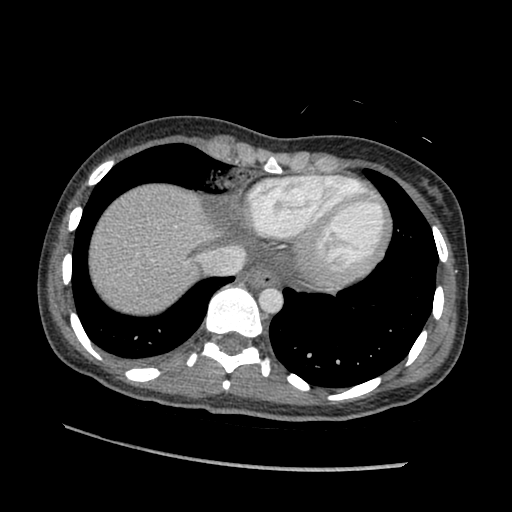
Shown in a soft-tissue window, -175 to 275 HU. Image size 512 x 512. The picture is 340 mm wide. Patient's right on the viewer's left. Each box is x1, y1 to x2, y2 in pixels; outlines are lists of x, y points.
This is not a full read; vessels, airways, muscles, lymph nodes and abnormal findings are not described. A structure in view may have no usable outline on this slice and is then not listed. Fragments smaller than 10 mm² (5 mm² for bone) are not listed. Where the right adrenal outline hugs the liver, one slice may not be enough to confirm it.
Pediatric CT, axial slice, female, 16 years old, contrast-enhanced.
Outlined structures:
Right lung: outline [176, 143, 197, 148, 220, 162, 220, 167, 209, 174, 201, 189, 148, 182, 116, 197, 102, 212, 91, 233, 87, 249, 91, 284, 99, 298, 112, 310, 129, 316, 151, 317, 164, 312, 201, 280, 219, 277, 229, 281, 211, 295, 201, 323, 182, 343, 157, 355, 121, 357, 94, 343, 78, 316, 72, 291, 72, 252, 76, 229, 93, 189, 116, 164, 148, 148]
Liver: outline [151, 183, 184, 188, 220, 205, 228, 220, 228, 229, 223, 236, 230, 242, 241, 244, 245, 255, 236, 272, 203, 275, 161, 310, 151, 314, 130, 314, 109, 306, 96, 290, 88, 265, 90, 244, 96, 225, 108, 206, 129, 190]
Spinal canal: outline [226, 332, 237, 332, 243, 338, 244, 345, 238, 353, 227, 353, 220, 348, 220, 337]
Heart: outline [274, 174, 344, 174, 371, 185, 385, 201, 392, 220, 389, 240, 374, 267, 362, 278, 336, 291, 326, 292, 302, 285, 296, 277, 292, 244, 257, 236, 243, 217, 242, 202, 246, 191, 257, 180]
Esophagus: outline [261, 267, 272, 268, 278, 273, 280, 282, 277, 286, 254, 288, 248, 284, 248, 274, 251, 271]
Left lung: outline [367, 170, 390, 178, 409, 197, 431, 231, 437, 253, 431, 310, 409, 350, 396, 363, 360, 383, 319, 385, 291, 371, 276, 356, 270, 340, 270, 324, 284, 307, 285, 289, 297, 294, 329, 295, 338, 302, 341, 293, 364, 282, 386, 256, 394, 235, 394, 218, 388, 202, 367, 177]
Left breast: outline [389, 149, 401, 152, 423, 164, 435, 173, 451, 190, 461, 213, 464, 230, 464, 241, 459, 247, 454, 247, 450, 243, 438, 215, 426, 197, 384, 161, 384, 154]
Bones: outline [67, 254, 69, 254, 71, 257, 71, 274, 69, 281, 67, 283, 64, 283, 62, 275, 62, 262]; outline [77, 207, 81, 209, 81, 215, 76, 227, 70, 230, 68, 228, 69, 215]; outline [73, 313, 79, 320, 90, 342, 92, 349, 98, 354, 100, 359, 91, 354, 77, 338, 70, 320, 70, 317]; outline [109, 161, 113, 162, 110, 168, 97, 182, 94, 184, 90, 184, 88, 182, 93, 172, 102, 164]; outline [134, 368, 155, 368, 159, 372, 159, 374, 156, 377, 147, 381, 135, 381, 129, 379, 126, 375, 127, 371]; x1=187 y1=354 x2=196 y2=366; outline [209, 342, 215, 344, 220, 351, 229, 356, 241, 353, 243, 350, 249, 347, 255, 348, 257, 350, 259, 360, 261, 362, 266, 359, 268, 360, 268, 374, 266, 376, 262, 374, 262, 367, 261, 364, 258, 362, 242, 364, 237, 366, 231, 372, 227, 372, 219, 362, 202, 353, 205, 344]; outline [228, 288, 240, 288, 246, 291, 255, 302, 261, 325, 261, 331, 258, 334, 252, 337, 246, 336, 235, 330, 217, 333, 207, 328, 206, 319, 211, 300, 218, 293]; x1=223 y1=381 x2=229 y2=389; x1=264 y1=157 x2=281 y2=173; x1=287 y1=374 x2=309 y2=390; outline [375, 378, 379, 378, 380, 382, 372, 390, 360, 396, 341, 400, 333, 400, 328, 398, 329, 396, 340, 394, 355, 386]; outline [424, 331, 427, 334, 425, 343, 416, 358, 410, 364, 407, 365, 406, 363, 408, 360, 410, 350, 417, 338]; outline [434, 226, 438, 229, 441, 234, 447, 248, 448, 254, 445, 261, 442, 261, 438, 254, 433, 233]; outline [438, 287, 442, 289, 444, 302, 441, 315, 437, 319, 433, 314, 433, 301, 435, 292]
Skin surface: outline [166, 116, 217, 118, 278, 138, 318, 135, 365, 138, 394, 148, 434, 172, 448, 186, 459, 205, 469, 271, 465, 336, 449, 372, 417, 399, 372, 415, 348, 421, 285, 423, 139, 401, 112, 391, 69, 367, 48, 342, 38, 307, 38, 265, 52, 214, 73, 175, 95, 150, 127, 128]